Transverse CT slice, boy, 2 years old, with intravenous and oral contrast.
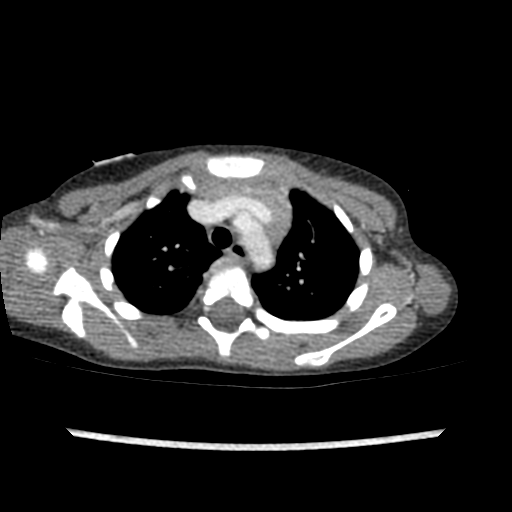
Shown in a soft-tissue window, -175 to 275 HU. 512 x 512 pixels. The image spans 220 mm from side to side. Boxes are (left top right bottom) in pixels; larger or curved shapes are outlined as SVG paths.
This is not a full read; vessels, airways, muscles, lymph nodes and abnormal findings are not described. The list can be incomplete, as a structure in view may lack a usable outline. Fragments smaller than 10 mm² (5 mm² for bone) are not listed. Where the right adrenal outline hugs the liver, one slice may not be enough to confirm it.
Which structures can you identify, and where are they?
Spinal canal: (213 299 239 328)
Right lung: outline M172 191L187 195V214L203 227L209 237L216 228H224L229 232L231 242L202 274L200 283L184 307L171 313H151L131 303L118 287L112 270V256L121 235L141 214L158 205Z
Left lung: outline M295 192L306 195L330 212L359 254L351 290L339 307L322 317L275 315L263 305L252 284L255 277L269 272L278 262V252L294 221L292 196Z with a hole M298 251H302L306 258L301 263L300 272L295 270Z
Thymus: outline M196 174L208 175L223 181L260 177L277 179L279 186L276 201L287 207L291 213L288 227L278 243L274 245L264 227L273 219V212L265 202L251 195L239 192H231L220 197H205L196 187L194 180Z
Esophagus: (230 242 249 262)
Bones: (27 249 47 272); outline M71 267L89 283L92 291L117 318L121 327L104 311L86 301H80L78 303L82 312V326L85 333L83 336H79L64 322L62 319V312L71 298L65 293L55 294L53 292L62 274Z; (100 267 112 290); (105 232 119 255); (114 301 140 319); (126 332 136 346); (146 198 158 209); (182 176 195 189); outline M200 317L207 318L216 330L228 334L236 332L239 329L242 322L245 319L249 318L257 329L266 328L269 334L265 339H262L253 331H242L232 341L230 345L229 354L222 355L219 351L218 344L215 339L198 322V319Z; (203 267 252 310); (207 157 263 177); outline M258 309H261L268 314L284 321L305 322L334 319L337 321V324L333 329L325 333L287 334L280 331H274L261 321L256 315V311Z; outline M384 303H389L396 309L395 315L388 321L335 350L329 356L327 361L320 365H313L310 363L298 364L295 362V359L302 354L318 352L352 336L369 321L376 309Z; (334 205 353 231); (347 284 367 310); (360 248 372 275)
Skin surface: outline M194 144L280 146L335 158L379 177L400 198L416 240L446 267L454 281L456 304L447 324L424 345L387 365L351 373L287 378L192 370L110 368L20 335L1 305L4 301L0 276L1 219L46 196L72 176L102 160Z